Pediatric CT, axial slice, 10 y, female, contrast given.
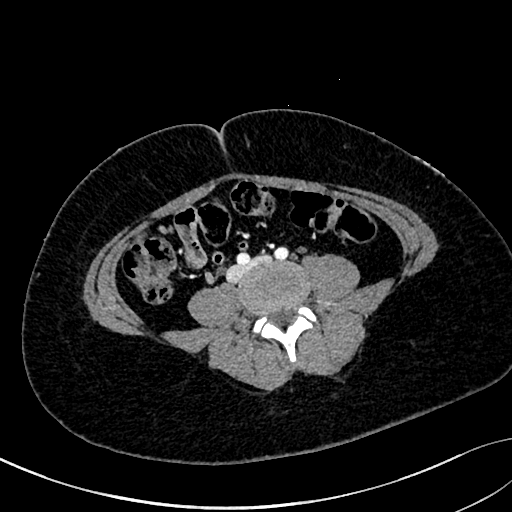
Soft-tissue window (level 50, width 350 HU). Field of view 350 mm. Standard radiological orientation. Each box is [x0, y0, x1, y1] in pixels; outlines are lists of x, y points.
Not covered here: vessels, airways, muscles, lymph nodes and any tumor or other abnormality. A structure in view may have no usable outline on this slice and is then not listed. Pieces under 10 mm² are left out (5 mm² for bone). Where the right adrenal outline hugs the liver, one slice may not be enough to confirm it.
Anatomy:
| Organ or tissue | Where |
|---|---|
| Large intestine | outline 153,236 166,238 173,247 177,260 177,266 169,276 174,285 173,295 162,304 145,301 138,287 126,278 120,264 121,256 127,247 139,240; [196, 200, 232, 247]; [229, 179, 276, 217]; outline 293,190 324,193 361,207 375,219 378,225 376,236 370,241 355,243 333,231 324,233 292,223 288,214 292,208 290,193 |
| Small intestine | [133, 230, 148, 240]; outline 187,205 192,205 194,208 195,232 207,258 207,262 205,265 196,269 190,268 187,265 184,259 184,244 172,223 173,214 178,209; [211, 251, 224, 265]; [237, 241, 248, 251] |
| Skeleton | outline 301,307 308,308 314,315 315,320 311,320 307,317 305,319 312,326 310,328 304,329 296,338 294,344 295,360 291,361 285,346 279,340 274,337 264,337 261,334 260,330 257,332 254,330 254,326 259,319 264,317 266,319 264,322 265,325 269,323 275,326 284,334 299,316 303,318 305,317 303,314 298,312 298,310 |
| Outer skin contour | outline 274,108 325,114 368,130 436,168 473,201 510,245 510,372 480,391 409,421 347,443 300,455 235,465 190,467 142,461 87,443 61,425 38,400 26,374 22,355 26,291 56,214 89,172 121,147 143,136 181,124 219,126 247,112 |